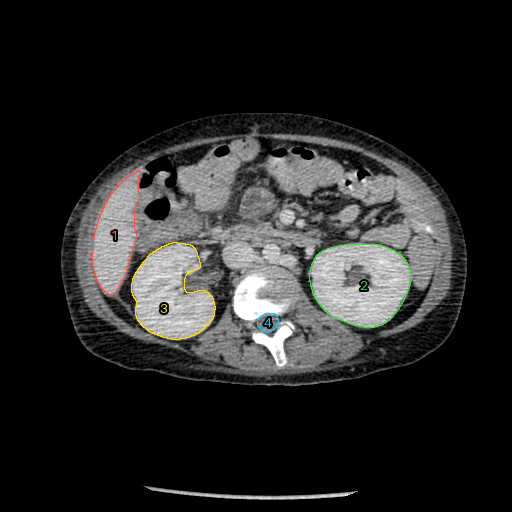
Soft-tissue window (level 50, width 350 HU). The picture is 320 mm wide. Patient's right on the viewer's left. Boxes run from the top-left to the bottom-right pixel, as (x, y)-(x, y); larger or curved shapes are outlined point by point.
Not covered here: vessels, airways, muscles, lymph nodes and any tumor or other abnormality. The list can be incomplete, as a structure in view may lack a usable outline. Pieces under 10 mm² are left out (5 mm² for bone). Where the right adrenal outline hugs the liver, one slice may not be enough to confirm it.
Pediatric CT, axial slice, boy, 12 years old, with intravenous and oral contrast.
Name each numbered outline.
1: liver
2: left kidney
3: right kidney
4: spinal canal
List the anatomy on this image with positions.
Liver: outline (138, 170) (140, 171) (139, 199) (134, 211) (135, 243) (119, 287) (113, 294) (108, 294) (100, 287) (92, 266) (94, 232) (102, 208) (110, 194) (127, 176)
Right kidney: outline (172, 242) (192, 245) (199, 258) (200, 267) (185, 276) (185, 290) (208, 292) (215, 306) (213, 318) (201, 331) (180, 339) (162, 337) (143, 327) (136, 318) (136, 301) (131, 292) (132, 278) (142, 262) (150, 253)
Small intestine: outline (164, 193) (168, 193) (171, 196) (172, 206) (175, 209) (191, 208) (200, 217) (202, 227) (192, 235) (164, 241) (142, 254) (136, 249) (138, 241) (137, 211) (146, 200); (239, 186)-(277, 220); outline (359, 166) (369, 167) (378, 174) (395, 173) (408, 180) (427, 205) (435, 226) (435, 234) (425, 229) (414, 231) (402, 248) (378, 241) (363, 240) (361, 237) (367, 231) (400, 222) (403, 218) (395, 200) (366, 204) (340, 190) (339, 185) (348, 170)
Large intestine: outline (246, 136) (258, 139) (262, 144) (261, 150) (253, 160) (242, 164) (235, 172) (227, 200) (218, 209) (199, 209) (192, 195) (185, 206) (178, 207) (173, 193) (167, 190) (149, 195) (141, 201) (140, 178) (146, 162) (168, 155) (181, 166) (192, 164) (201, 160) (214, 145); outline (279, 145) (307, 146) (341, 164) (345, 169) (336, 183) (317, 187) (310, 194) (281, 189) (276, 185) (275, 177) (262, 164) (267, 151); (408, 232)-(437, 289)
Duodenum: outline (241, 224) (250, 227) (253, 227) (258, 224) (270, 224) (279, 230) (299, 232) (307, 236) (317, 238) (321, 240) (323, 243) (304, 243) (298, 245) (285, 238) (269, 236) (257, 236) (247, 240) (241, 238) (222, 237) (223, 233) (226, 230)
Spinal canal: (257, 313)-(278, 332)
Left kidney: outline (344, 244) (385, 246) (400, 254) (409, 266) (411, 280) (407, 293) (397, 311) (381, 325) (364, 327) (337, 319) (322, 308) (312, 293) (309, 271) (315, 256) (322, 250)
Skeleton: outline (253, 275) (256, 275) (259, 278) (261, 277) (265, 281) (265, 284) (260, 286) (256, 290) (255, 297) (258, 300) (266, 300) (272, 304) (283, 305) (281, 311) (276, 313) (265, 312) (254, 319) (244, 319) (237, 314) (234, 309) (234, 296) (237, 287) (248, 276); outline (288, 322) (293, 327) (290, 328) (291, 333) (282, 342) (285, 363) (282, 365) (277, 365) (276, 360) (270, 350) (264, 344) (257, 343) (252, 337) (252, 335) (254, 333) (262, 333) (271, 338) (283, 325) (286, 326)
Outer skin contour: outline (236, 112) (306, 114) (357, 128) (398, 148) (436, 180) (457, 212) (467, 255) (465, 289) (459, 315) (450, 334) (437, 348) (407, 365) (362, 377) (287, 386) (197, 381) (129, 369) (106, 361) (85, 347) (70, 317) (60, 265) (64, 229) (74, 206) (93, 180) (132, 146) (190, 120)